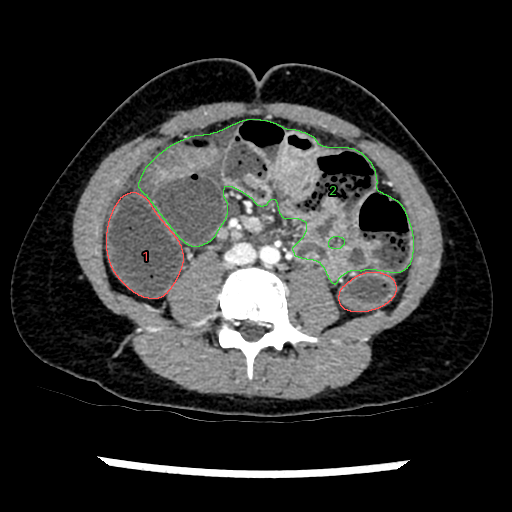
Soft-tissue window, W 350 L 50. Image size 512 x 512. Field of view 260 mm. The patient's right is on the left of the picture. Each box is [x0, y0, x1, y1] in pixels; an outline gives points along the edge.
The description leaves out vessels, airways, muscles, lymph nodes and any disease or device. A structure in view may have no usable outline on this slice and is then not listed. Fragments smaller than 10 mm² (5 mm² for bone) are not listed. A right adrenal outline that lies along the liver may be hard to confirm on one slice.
Axial CT image, female, 10 years old, IV contrast given.
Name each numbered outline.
1: large intestine
2: small intestine
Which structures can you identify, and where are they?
Small intestine: outline 246,119 267,120 287,129 305,132 323,146 348,147 361,152 375,170 377,189 397,200 409,220 413,252 407,268 400,272 351,270 334,284 319,262 294,255 292,247 306,230 304,221 283,218 274,199 260,206 231,186 225,186 223,190 227,214 215,236 199,246 188,245 180,239 138,187 145,167 159,153 180,140 216,132 with a hole 334,236 344,240 339,248 328,245; about 64.8 cm² on this slice
Large intestine: outline 130,192 136,192 149,201 181,245 183,262 179,274 167,293 158,298 143,297 129,289 115,274 108,259 108,221 120,197; [338, 272, 396, 311]; about 19.9 cm² on this slice
Skeleton: outline 247,268 263,270 280,281 285,293 288,322 299,332 316,339 295,343 288,340 282,344 281,349 272,345 262,347 254,357 250,378 246,356 242,350 236,347 225,348 219,343 219,333 224,326 238,332 250,343 258,341 274,329 271,322 248,317 228,319 222,313 219,299 224,285 231,274
Outer skin contour: outline 208,58 235,60 256,70 281,64 307,64 341,74 377,97 434,161 471,221 485,257 492,289 492,316 486,340 472,363 452,382 433,393 408,401 338,413 291,417 213,415 120,399 92,383 52,367 27,347 12,314 11,279 24,236 48,192 94,131 134,91 170,68